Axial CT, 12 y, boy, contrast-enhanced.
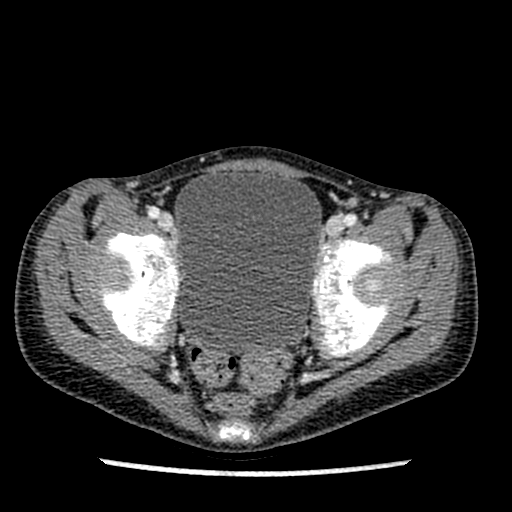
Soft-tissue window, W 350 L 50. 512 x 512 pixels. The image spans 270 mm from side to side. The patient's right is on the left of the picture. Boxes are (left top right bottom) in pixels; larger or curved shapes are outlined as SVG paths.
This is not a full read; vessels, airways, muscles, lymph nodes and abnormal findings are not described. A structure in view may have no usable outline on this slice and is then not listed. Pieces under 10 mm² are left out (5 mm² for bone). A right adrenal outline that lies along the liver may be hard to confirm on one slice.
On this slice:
Urinary bladder: outline M220 172H263L291 178L304 185L319 205L320 223L312 261L308 314L297 334L280 345L247 352L223 351L201 342L182 325V270L176 201L183 187L192 179Z. Large intestine at outline M188 340H193L216 352L241 356L285 349L290 353L289 368L280 388L270 395H257L233 380L222 387H208L197 379L189 364Z. The rectum is at (212 391 257 417). Left femoral head at (364 277 383 294). The other bones are at outline M119 233L132 236L153 234L160 238L179 278L178 294L164 331L158 333L149 345L134 341L122 333L112 317V311L106 307L112 304L115 292H125L128 289L131 273L125 265L127 262L109 242Z; (220 427 249 439); outline M347 240L374 245L381 250L378 263H365L361 267L362 277L356 282L360 284L356 287V292L361 304L385 314L361 347L343 354H333L331 352L334 350L325 343L327 338L321 322L325 315L320 314L318 307L322 269L320 253L328 244Z. Skin surface: outline M235 146L286 150L381 185L425 194L443 204L459 219L474 254L478 327L471 357L454 380L426 395L307 441L262 453L224 455L196 449L121 421L58 391L30 368L16 337L14 292L24 240L45 205L59 192L82 180L140 174L183 158Z.